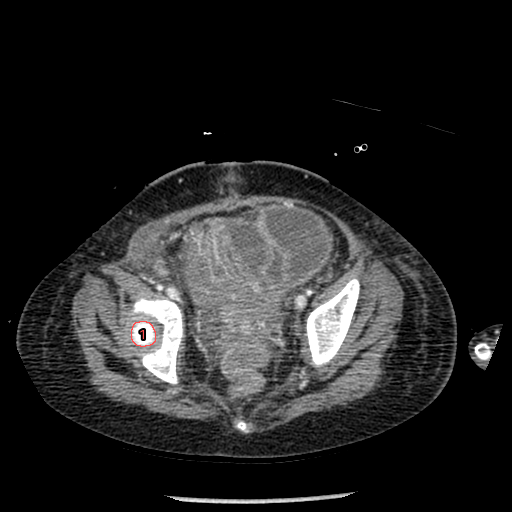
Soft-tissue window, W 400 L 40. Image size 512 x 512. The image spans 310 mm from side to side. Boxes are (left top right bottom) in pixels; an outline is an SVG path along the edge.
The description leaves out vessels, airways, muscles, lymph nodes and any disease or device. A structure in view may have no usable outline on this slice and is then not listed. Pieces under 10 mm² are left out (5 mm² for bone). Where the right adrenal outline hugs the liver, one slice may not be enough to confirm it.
Axial CT, female, 8 years old, contrast-enhanced.
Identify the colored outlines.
1: right femoral head
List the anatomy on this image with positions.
Right femoral head: (131 321 155 346); 2.0 cm²
Other bones: outline M141 299L154 301L167 300L174 303L181 314L182 334L176 353L175 383L163 380L143 364L142 360L145 355L154 353L161 347L164 325L151 314H147L143 311H134L135 304Z; outline M353 279L359 284V290L345 337L329 360L316 364L309 348L307 319L316 308L338 294Z
Skin surface: outline M258 160L291 164L323 177L384 220L429 263L451 300L459 338L453 368L440 393L417 414L374 437L326 451L265 459L179 455L136 447L88 429L54 409L32 379L16 338L20 313L38 283L158 177L194 162Z